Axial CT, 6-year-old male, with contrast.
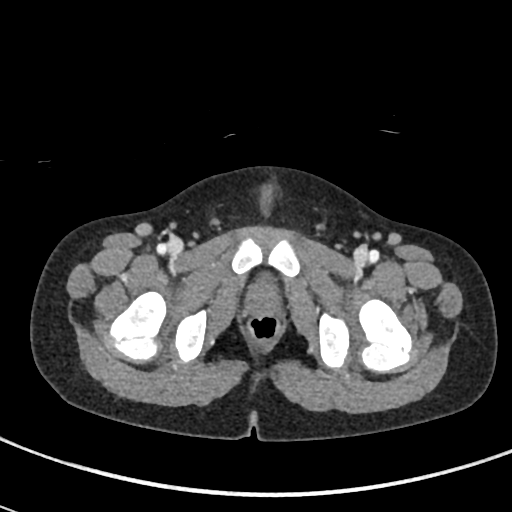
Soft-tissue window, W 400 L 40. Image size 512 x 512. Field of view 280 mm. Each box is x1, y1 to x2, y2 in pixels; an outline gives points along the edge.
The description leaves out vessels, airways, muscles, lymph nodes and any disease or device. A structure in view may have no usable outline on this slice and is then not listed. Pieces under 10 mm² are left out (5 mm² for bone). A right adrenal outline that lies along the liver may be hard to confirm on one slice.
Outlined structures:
Right proximal femur: outline [147, 292, 157, 292, 162, 297, 165, 313, 155, 335, 156, 352, 145, 359, 138, 359, 130, 357, 120, 350, 117, 346, 118, 341, 110, 329, 114, 321, 141, 295]
Prostate: x1=244 y1=284 x2=281 y2=310
Rectum: x1=245 y1=314 x2=280 y2=346
Urinary bladder: x1=256 y1=270 x2=273 y2=284
Left proximal femur: outline [371, 300, 379, 300, 386, 304, 409, 336, 410, 347, 407, 352, 407, 361, 391, 369, 371, 369, 366, 366, 362, 357, 363, 350, 370, 343, 360, 322, 359, 314, 362, 306]
Other bones: x1=175 y1=310 x2=206 y2=361; x1=232 y1=239 x2=261 y2=274; x1=268 y1=240 x2=299 y2=276; x1=319 y1=314 x2=348 y2=367
Skin surface: outline [253, 166, 292, 168, 319, 176, 378, 213, 441, 234, 472, 256, 487, 282, 497, 330, 494, 370, 486, 389, 475, 402, 452, 415, 382, 433, 319, 441, 272, 442, 202, 439, 134, 427, 78, 409, 51, 388, 34, 361, 30, 317, 40, 275, 57, 244, 87, 222, 151, 208, 204, 178]